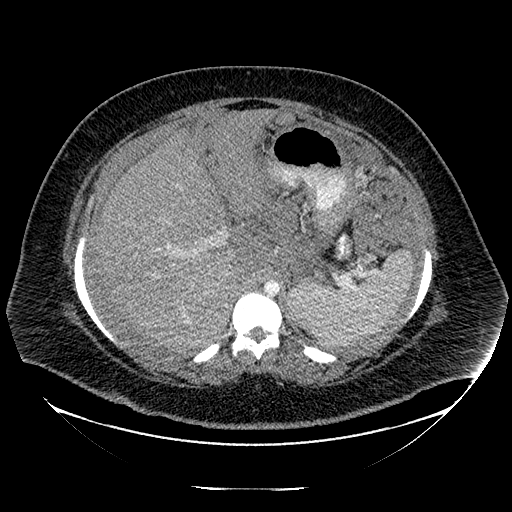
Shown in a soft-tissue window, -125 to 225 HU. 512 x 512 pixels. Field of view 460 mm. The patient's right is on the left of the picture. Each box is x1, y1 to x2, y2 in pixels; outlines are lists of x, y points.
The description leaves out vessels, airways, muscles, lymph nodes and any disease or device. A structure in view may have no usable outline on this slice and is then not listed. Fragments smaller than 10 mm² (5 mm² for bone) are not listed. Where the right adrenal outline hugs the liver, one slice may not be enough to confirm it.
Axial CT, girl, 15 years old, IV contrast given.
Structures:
[{"structure": "vertebral canal", "location": ["x1=249 y1=326 x2=265 y2=340"]},
{"structure": "liver", "location": ["outline [215, 108, 276, 110, 253, 148, 254, 164, 267, 185, 254, 224, 255, 234, 282, 258, 283, 266, 276, 275, 238, 295, 225, 325, 210, 344, 178, 357, 161, 357, 137, 343, 108, 294, 97, 247, 98, 223, 113, 187, 134, 164, 193, 116]"]},
{"structure": "spleen", "location": ["outline [398, 248, 409, 251, 415, 264, 414, 272, 404, 300, 374, 335, 347, 345, 329, 345, 315, 338, 288, 308, 287, 294, 297, 284, 313, 280, 339, 292, 350, 292, 377, 272, 387, 256]"]},
{"structure": "stomach", "location": ["outline [296, 122, 315, 124, 331, 132, 341, 142, 352, 163, 352, 200, 342, 224, 325, 247, 319, 246, 312, 236, 309, 212, 311, 184, 301, 180, 292, 189, 275, 187, 269, 183, 259, 162, 262, 151, 272, 138, 282, 128]"]},
{"structure": "large bowel", "location": ["x1=334 y1=229 x2=353 y2=264"]},
{"structure": "bone", "location": ["outline [83, 238, 84, 241, 82, 250, 82, 275, 84, 279, 84, 284, 92, 308, 99, 321, 110, 334, 112, 338, 111, 339, 104, 333, 91, 317, 83, 305, 76, 289, 74, 269, 75, 258, 78, 246]", "outline [212, 344, 218, 345, 216, 353, 207, 360, 199, 362, 195, 361, 195, 357]", "x1=232 y1=293 x2=281 y2=358", "outline [306, 346, 316, 348, 322, 352, 333, 356, 335, 359, 328, 362, 316, 361, 304, 352]", "outline [427, 252, 430, 254, 431, 261, 430, 281, 421, 303, 411, 315, 410, 313, 418, 294, 420, 281, 422, 278, 422, 272, 424, 269, 425, 256]"]},
{"structure": "body surface (skin)", "location": ["outline [209, 66, 292, 66, 337, 74, 381, 93, 422, 129, 455, 178, 508, 296, 492, 355, 471, 383, 449, 383, 385, 409, 329, 425, 242, 431, 205, 429, 141, 415, 101, 399, 23, 359, 9, 323, 7, 303, 33, 203, 62, 145, 87, 114, 122, 90, 172, 72]"]}]